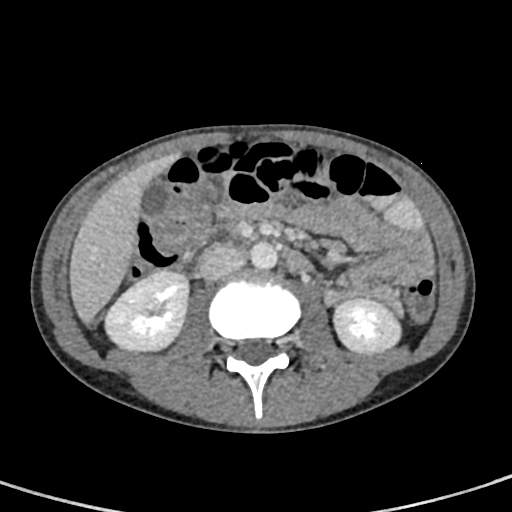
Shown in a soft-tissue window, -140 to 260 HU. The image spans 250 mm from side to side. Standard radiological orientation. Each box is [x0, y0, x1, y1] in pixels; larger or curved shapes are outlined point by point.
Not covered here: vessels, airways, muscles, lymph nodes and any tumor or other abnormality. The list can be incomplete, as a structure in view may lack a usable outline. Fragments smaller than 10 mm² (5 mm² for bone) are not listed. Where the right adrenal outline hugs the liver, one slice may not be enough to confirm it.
Transverse CT slice, male aged 9, contrast given.
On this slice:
Liver: outline 177,152 181,154 141,191 131,255 123,277 91,320 84,322 74,304 70,278 72,253 84,221 99,199 125,176 149,162. Right kidney: outline 160,272 179,274 188,283 188,298 181,329 168,345 157,350 138,351 118,345 110,338 105,327 109,311 129,289. The large intestine is at outline 204,145 220,149 213,158 198,164 215,186 214,218 209,231 172,269 160,269 129,284 126,274 134,251 138,219 154,221 170,209 173,190 163,177 165,173 184,156 194,160 195,152; [226, 139, 249, 159]; outline 420,275 431,276 435,281 435,297 433,309 429,320 424,324 417,324 413,321 404,303 402,295 404,289 408,285 414,284. Gallbladder: outline 154,180 162,181 169,188 171,192 171,201 168,208 162,214 151,219 147,219 140,213 140,200 145,189. Duodenum: outline 221,224 227,224 231,226 247,238 250,241 249,250 245,252 234,245 223,242 212,243 203,251 199,257 192,276 187,276 180,273 177,269 178,265 186,261 192,251 208,236 214,227. Small intestine at outline 262,141 302,142 357,154 383,167 405,189 429,233 435,270 433,273 422,272 411,283 391,288 391,293 401,303 402,316 396,315 380,301 363,295 348,297 332,306 327,306 324,301 324,286 330,280 382,257 387,252 383,247 356,252 344,239 314,233 278,219 225,222 216,219 217,188 202,166 222,151 233,160 240,160 253,143; outline 285,249 292,249 302,254 313,266 315,272 293,273 288,271 282,265 279,259 280,253. Left kidney: outline 355,298 366,298 379,302 397,318 401,326 401,336 392,348 378,354 363,354 353,351 343,344 335,328 334,313 337,306. Skeleton at outline 231,282 262,286 269,283 279,286 297,300 299,317 287,331 274,337 242,339 224,337 212,326 210,306 217,293; outline 280,354 285,354 287,356 287,365 282,368 273,369 266,378 261,391 261,416 257,417 254,408 254,397 252,394 252,390 245,378 239,372 231,371 228,369 228,358 232,357 236,360 241,360 251,366 258,366 268,359. The outer skin contour is at outline 272,124 318,126 379,143 416,164 443,191 465,232 475,277 471,318 453,354 424,382 383,405 329,425 282,433 228,432 169,421 114,401 74,377 46,345 36,324 30,294 36,248 61,199 99,165 154,138 200,127.